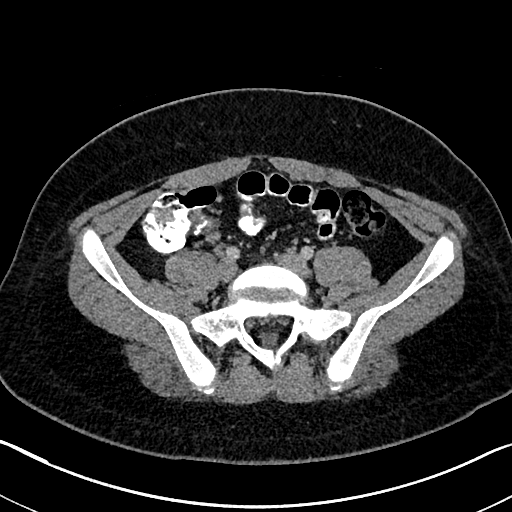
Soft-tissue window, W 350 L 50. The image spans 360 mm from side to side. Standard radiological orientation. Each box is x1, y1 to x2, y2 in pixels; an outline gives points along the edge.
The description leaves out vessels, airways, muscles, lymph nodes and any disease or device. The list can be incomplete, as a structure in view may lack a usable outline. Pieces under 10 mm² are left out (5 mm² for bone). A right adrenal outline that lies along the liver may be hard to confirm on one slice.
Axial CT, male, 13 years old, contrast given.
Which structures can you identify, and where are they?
Large intestine: outline [200, 185, 215, 186, 217, 189, 215, 202, 210, 206, 187, 210, 190, 227, 185, 234, 186, 243, 183, 248, 171, 253, 159, 252, 148, 242, 141, 228, 141, 221, 148, 208, 163, 192]; x1=341 y1=188 x2=387 y2=241. The small intestine is at x1=188 y1=209 x2=219 y2=235; outline [252, 169, 265, 174, 277, 172, 292, 183, 305, 183, 335, 190, 340, 196, 335, 235, 327, 241, 319, 240, 315, 234, 318, 220, 309, 206, 297, 207, 291, 205, 285, 197, 270, 195, 263, 195, 252, 203, 256, 212, 266, 218, 263, 228, 254, 236, 244, 233, 238, 226, 239, 201, 235, 194, 235, 183, 242, 172]. The bones are at outline [89, 230, 98, 237, 122, 281, 137, 299, 152, 309, 176, 317, 185, 324, 191, 340, 214, 368, 215, 373, 209, 384, 197, 385, 188, 377, 162, 324, 112, 285, 91, 264, 83, 251, 83, 237]; outline [241, 298, 268, 304, 296, 300, 301, 306, 310, 310, 336, 310, 348, 313, 350, 318, 348, 324, 338, 328, 325, 339, 318, 340, 305, 331, 300, 332, 295, 341, 279, 356, 279, 362, 270, 367, 246, 349, 236, 337, 220, 346, 208, 336, 196, 331, 191, 322, 198, 316, 235, 304] with a hole [269, 312, 294, 317, 292, 331, 275, 358, 270, 350, 258, 347, 243, 328, 243, 321, 248, 316, 265, 315]; outline [262, 266, 276, 266, 292, 272, 303, 282, 306, 289, 305, 294, 300, 295, 288, 287, 272, 288, 252, 285, 236, 290, 233, 289, 233, 284, 240, 275, 252, 268]; outline [442, 237, 452, 243, 453, 259, 450, 263, 400, 303, 381, 314, 371, 327, 349, 377, 342, 381, 332, 380, 328, 375, 331, 358, 346, 340, 358, 318, 365, 311, 382, 306, 399, 296, 414, 280, 434, 246]. Skin surface: outline [235, 88, 329, 92, 373, 102, 424, 127, 479, 177, 497, 204, 511, 235, 510, 395, 449, 427, 391, 449, 336, 461, 259, 465, 255, 468, 251, 465, 162, 459, 115, 447, 40, 415, 1, 385, 1, 277, 12, 262, 32, 206, 52, 174, 92, 138, 133, 114, 181, 98].